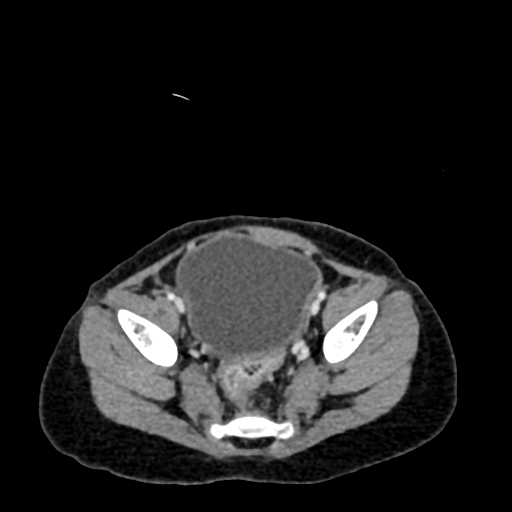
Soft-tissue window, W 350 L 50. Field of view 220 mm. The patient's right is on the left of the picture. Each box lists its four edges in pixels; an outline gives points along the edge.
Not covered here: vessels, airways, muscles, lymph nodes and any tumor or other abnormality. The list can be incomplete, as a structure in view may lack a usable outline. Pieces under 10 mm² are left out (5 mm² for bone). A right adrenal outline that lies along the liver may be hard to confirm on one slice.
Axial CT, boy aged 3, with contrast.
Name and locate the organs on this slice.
| Label | Position |
|---|---|
| Large intestine | outline (284, 348) (286, 349) (285, 359) (278, 370) (271, 373) (255, 389) (248, 387) (243, 383) (239, 370) (232, 361) (233, 360) (262, 358) (277, 353) |
| Urinary bladder | outline (222, 233) (247, 234) (293, 250) (310, 259) (319, 270) (319, 286) (306, 308) (301, 329) (277, 351) (247, 358) (221, 356) (206, 348) (190, 328) (184, 302) (176, 287) (176, 268) (186, 252) |
| Rectum | left=218, top=362, right=249, bottom=405 |
| Skeleton | outline (122, 309) (151, 322) (164, 331) (174, 341) (177, 355) (175, 361) (171, 365) (163, 366) (154, 363) (135, 346) (119, 322) (118, 312); left=211, top=417, right=292, bottom=441; outline (371, 301) (376, 303) (377, 310) (373, 321) (362, 340) (356, 348) (342, 360) (337, 362) (328, 361) (323, 350) (323, 343) (327, 333) (345, 317) |
| Outer skin contour | outline (230, 214) (283, 216) (322, 222) (367, 240) (392, 258) (433, 305) (452, 345) (457, 372) (456, 401) (451, 417) (437, 435) (392, 459) (310, 484) (247, 481) (200, 485) (148, 484) (86, 467) (60, 452) (49, 441) (39, 418) (40, 383) (62, 330) (90, 288) (109, 270) (164, 232) (193, 220) |